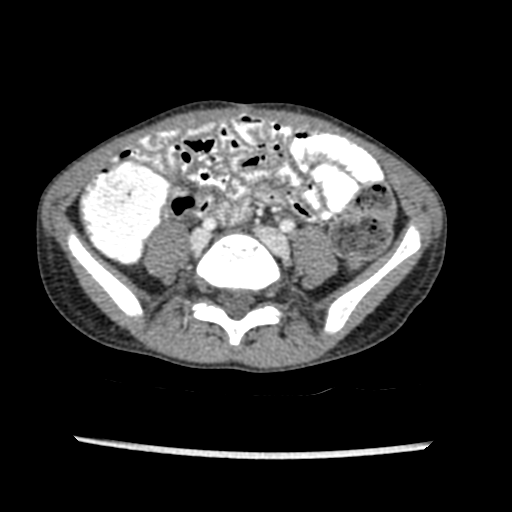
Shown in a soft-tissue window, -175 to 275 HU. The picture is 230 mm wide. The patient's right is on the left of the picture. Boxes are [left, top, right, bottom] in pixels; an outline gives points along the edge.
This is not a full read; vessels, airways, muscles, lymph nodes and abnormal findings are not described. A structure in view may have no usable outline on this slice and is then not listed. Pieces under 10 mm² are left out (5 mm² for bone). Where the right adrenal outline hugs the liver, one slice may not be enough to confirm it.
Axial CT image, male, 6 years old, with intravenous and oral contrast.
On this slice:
Large bowel: outline 120,159 145,164 161,173 170,183 161,209 161,222 150,233 136,263 118,263 106,256 92,242 79,216 79,201 86,184 102,166; outline 379,181 385,181 389,185 396,203 396,210 391,220 392,240 385,251 368,259 358,270 353,271 334,253 328,238 329,227 333,218 358,191. Small bowel at outline 239,113 300,124 347,138 375,157 385,177 360,186 336,213 320,222 301,222 283,206 267,203 255,210 249,223 222,227 214,215 187,221 167,217 164,207 173,190 172,180 150,163 116,155 152,132. Bone: outline 71,234 78,239 83,247 99,264 134,295 141,308 140,314 128,315 123,311 77,260 68,245 68,239; outline 199,303 204,303 209,306 211,305 219,308 230,319 237,321 242,319 249,312 266,306 272,306 280,313 276,323 261,324 251,327 242,335 239,343 237,345 233,345 229,342 229,336 222,326 212,321 198,319 194,316 195,311 192,308 195,304; outline 232,234 245,235 259,243 277,266 278,278 262,288 251,289 220,287 200,276 196,270 204,256 217,242; outline 410,226 413,226 419,234 420,246 418,249 391,269 365,293 351,311 342,327 332,333 326,331 325,327 330,306 340,296 368,279 380,269 395,253. Body surface (skin): outline 201,100 289,103 324,112 384,144 431,184 445,211 443,260 428,293 391,335 369,348 339,359 288,371 260,373 188,367 110,347 85,335 59,312 44,287 36,245 38,205 47,185 64,167 101,142 160,112.